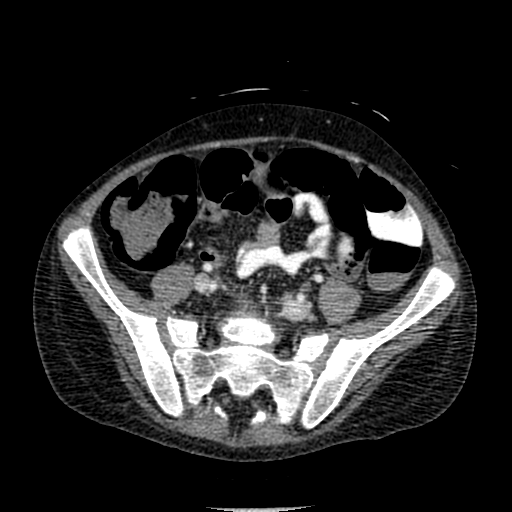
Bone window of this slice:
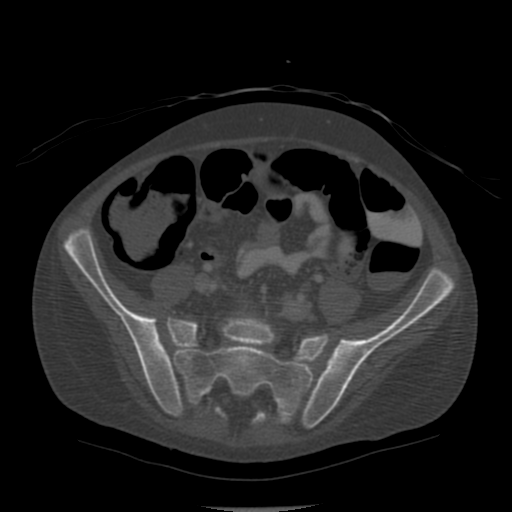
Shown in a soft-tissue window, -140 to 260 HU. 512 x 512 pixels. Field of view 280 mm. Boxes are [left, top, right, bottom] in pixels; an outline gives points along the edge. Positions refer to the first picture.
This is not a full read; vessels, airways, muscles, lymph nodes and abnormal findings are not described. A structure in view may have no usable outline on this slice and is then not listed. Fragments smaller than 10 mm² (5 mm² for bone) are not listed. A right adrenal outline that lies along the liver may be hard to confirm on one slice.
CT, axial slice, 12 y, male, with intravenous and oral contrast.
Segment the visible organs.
- Large bowel: outline 272,142 312,144 341,153 378,173 404,195 406,200 400,208 363,208 367,228 375,239 420,250 418,263 397,290 377,292 369,288 360,263 361,248 355,233 343,228 334,218 330,200 324,193 307,189 265,194 233,224 225,243 210,251 204,262 200,260 199,253 192,253 176,257 161,269 139,271 125,265 114,254 110,238 100,223 99,208 121,180 135,178 169,155; area 72.3 cm²
- Small bowel: outline 311,194 322,195 335,226 353,236 354,251 348,265 343,269 333,269 318,258 308,257 295,276 271,265 260,268 249,277 239,275 235,269 235,252 253,225 266,196 282,196 293,203 297,198; outline 406,203 409,203 414,209 421,224 423,234 421,243 418,245 410,245 399,241 386,240 376,237 371,231 366,210 394,211 403,207; area 25.5 cm²
- Bone: outline 81,228 89,231 97,261 110,289 130,311 155,320 159,339 170,357 177,349 167,326 170,318 194,322 197,327 196,347 206,352 234,345 236,342 224,334 224,326 232,319 250,318 269,327 272,339 258,347 281,362 291,361 305,338 326,335 327,342 322,351 308,362 315,380 342,339 373,336 396,319 411,303 433,268 448,275 453,281 453,288 414,323 372,351 353,375 337,404 311,427 304,424 302,415 313,383 301,393 295,410 283,422 274,392 268,384 262,383 242,395 235,393 224,377 218,376 209,390 193,402 188,397 184,376 176,367 173,372 182,409 175,415 167,412 150,390 136,348 122,320 64,248 69,235; [255, 412, 265, 421]
- Body surface (skin): outline 251,102 322,108 365,124 410,165 447,218 471,273 476,300 476,333 465,381 453,402 433,420 387,437 344,443 292,458 233,462 173,449 93,421 67,406 52,388 36,344 32,303 38,259 59,214 95,179 165,131 206,112